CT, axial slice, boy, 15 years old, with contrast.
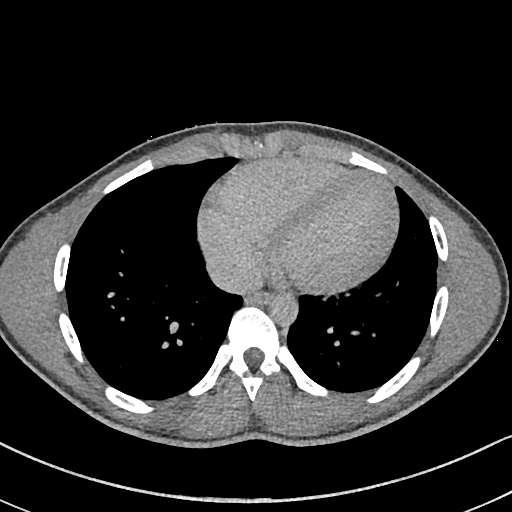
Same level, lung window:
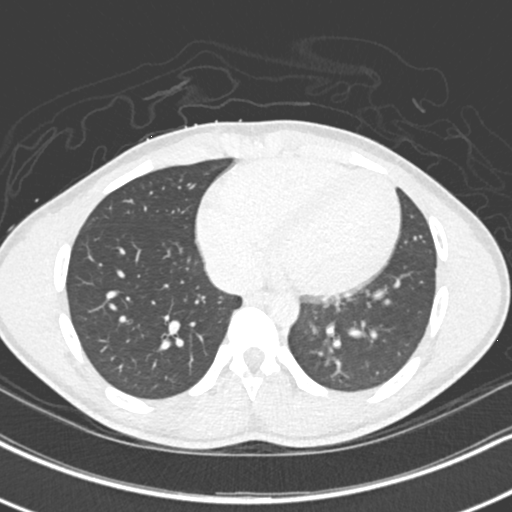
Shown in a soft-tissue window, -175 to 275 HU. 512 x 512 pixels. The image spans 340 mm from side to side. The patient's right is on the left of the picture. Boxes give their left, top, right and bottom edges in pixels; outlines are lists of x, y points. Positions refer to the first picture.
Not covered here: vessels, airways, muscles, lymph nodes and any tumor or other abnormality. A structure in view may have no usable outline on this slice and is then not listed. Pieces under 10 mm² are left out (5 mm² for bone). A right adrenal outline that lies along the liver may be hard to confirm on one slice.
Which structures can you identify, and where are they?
Vertebral canal: left=245, top=348, right=262, bottom=367
Right lung: outline (217, 158) (229, 158) (231, 166) (201, 198) (195, 218) (195, 241) (211, 282) (231, 295) (227, 331) (209, 368) (185, 391) (163, 399) (144, 399) (125, 393) (111, 385) (94, 368) (72, 324) (66, 296) (72, 245) (88, 215) (117, 188) (160, 168) with a hole (171, 321) (180, 324) (174, 334) (169, 332) with a hole (164, 340) (170, 344) (162, 349) (161, 344); area 124.9 cm²
Left lung: outline (397, 189) (411, 199) (427, 221) (437, 256) (435, 294) (425, 332) (404, 365) (381, 384) (358, 391) (329, 389) (315, 381) (294, 358) (288, 347) (290, 327) (298, 318) (302, 297) (324, 303) (332, 300) (337, 305) (342, 297) (348, 298) (359, 290) (386, 264) (400, 232) with a hole (329, 325) (334, 327) (332, 336) (325, 332) with a hole (351, 329) (358, 329) (362, 333) (359, 336) (351, 336) (349, 334); area 65.3 cm²
Heart: outline (271, 158) (305, 158) (366, 169) (382, 176) (390, 184) (398, 207) (397, 234) (385, 260) (371, 275) (352, 287) (332, 293) (278, 291) (267, 286) (235, 293) (213, 281) (198, 236) (202, 202) (210, 188) (232, 169); area 101.7 cm²
Esophagus: left=248, top=292, right=273, bottom=307; area 1.6 cm²
Bone: left=53, top=245, right=69, bottom=291; outline (61, 314) (64, 314) (68, 318) (77, 337) (82, 357) (81, 361) (78, 360) (72, 353) (61, 332) (59, 325) (59, 318); outline (147, 160) (151, 162) (151, 169) (137, 175) (108, 192) (104, 192) (105, 188) (111, 182); outline (109, 387) (143, 402) (152, 409) (146, 413) (137, 413) (116, 405) (106, 395) (106, 389); outline (247, 307) (257, 308) (272, 321) (279, 346) (286, 347) (301, 370) (326, 390) (325, 395) (314, 395) (299, 387) (277, 355) (275, 361) (279, 370) (267, 375) (264, 373) (260, 366) (265, 354) (256, 346) (250, 346) (243, 352) (247, 369) (241, 376) (230, 369) (232, 362) (230, 357) (210, 388) (198, 395) (190, 394) (189, 391) (212, 366) (220, 347) (230, 342) (228, 334) (233, 317); outline (250, 376) (259, 377) (262, 379) (255, 394) (255, 397) (252, 400) (250, 399) (242, 381) (242, 378); outline (352, 152) (355, 152) (380, 165) (385, 169) (386, 172) (377, 172) (350, 162) (349, 160) (352, 156); outline (414, 358) (419, 359) (418, 366) (412, 376) (398, 390) (378, 402) (368, 401) (368, 399) (372, 397) (385, 383) (396, 375); outline (431, 217) (434, 217) (441, 224) (446, 235) (448, 253) (447, 257) (444, 260) (439, 256) (435, 246) (432, 231) (430, 228); left=430, top=287, right=448, bottom=335
Body surface (skin): outline (280, 120) (336, 128) (383, 146) (449, 193) (482, 224) (495, 242) (510, 276) (510, 307) (489, 346) (453, 382) (402, 417) (338, 443) (296, 447) (252, 439) (218, 447) (176, 447) (134, 437) (105, 425) (60, 394) (1, 341) (0, 246) (31, 214) (118, 156) (158, 136) (218, 122)